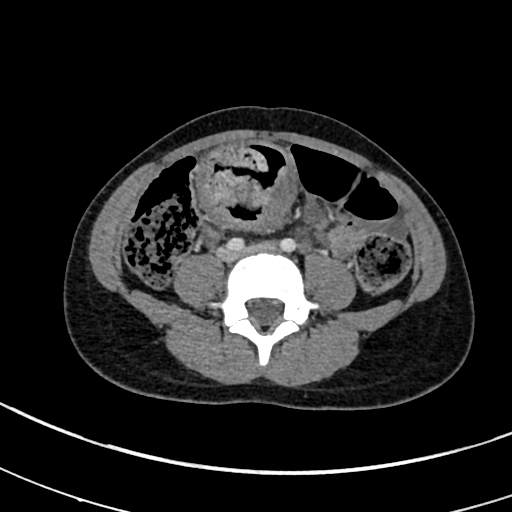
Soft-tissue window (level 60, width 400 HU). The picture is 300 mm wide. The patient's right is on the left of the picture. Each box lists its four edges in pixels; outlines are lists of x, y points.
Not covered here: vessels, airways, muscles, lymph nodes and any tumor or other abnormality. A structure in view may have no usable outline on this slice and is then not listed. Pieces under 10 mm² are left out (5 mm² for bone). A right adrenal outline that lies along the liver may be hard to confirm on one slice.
Pediatric CT, axial slice, girl aged 10, contrast given.
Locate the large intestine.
Outline (252, 138) (300, 142) (359, 164) (376, 175) (394, 195) (399, 203) (396, 215) (385, 221) (365, 221) (334, 203) (301, 192) (296, 196) (287, 220) (269, 233) (237, 232) (204, 221) (168, 286) (162, 290) (147, 286) (130, 271) (122, 254) (125, 223) (142, 187) (160, 168) (181, 156); outline (371, 231) (393, 235) (405, 241) (411, 250) (411, 267) (408, 273) (394, 287) (380, 295) (370, 295) (364, 292) (360, 288) (353, 270) (354, 248) (363, 235); 82.1 cm².
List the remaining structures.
- Small intestine: outline (343, 215) (352, 218) (365, 228) (365, 231) (356, 240) (351, 248) (351, 251) (347, 259) (345, 260) (338, 259) (332, 254) (327, 240) (328, 230); 3.8 cm²
- Bones: outline (260, 253) (279, 255) (291, 261) (301, 276) (305, 299) (317, 306) (308, 310) (306, 319) (296, 325) (296, 331) (272, 345) (264, 365) (260, 363) (257, 345) (244, 335) (229, 330) (221, 306) (228, 296) (228, 279) (236, 264) (246, 257) with a hole (252, 297) (276, 297) (285, 304) (283, 316) (286, 320) (271, 335) (260, 335) (246, 319) (244, 302)
- Skin surface: outline (235, 106) (299, 108) (339, 120) (385, 150) (435, 200) (461, 248) (474, 308) (471, 346) (462, 365) (447, 381) (405, 403) (367, 410) (316, 411) (257, 403) (187, 403) (157, 399) (123, 389) (100, 376) (81, 358) (66, 328) (63, 282) (72, 238) (86, 208) (125, 164) (155, 141) (198, 116)